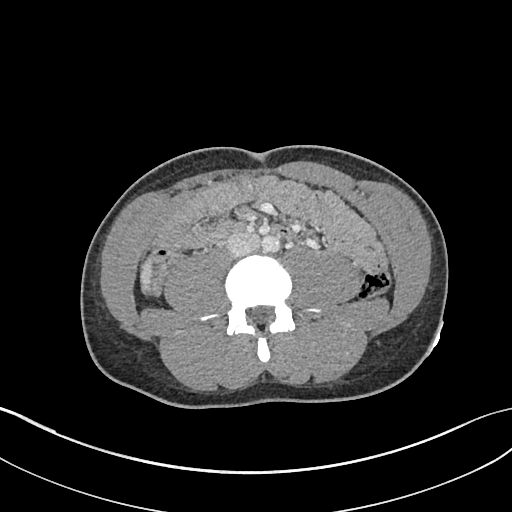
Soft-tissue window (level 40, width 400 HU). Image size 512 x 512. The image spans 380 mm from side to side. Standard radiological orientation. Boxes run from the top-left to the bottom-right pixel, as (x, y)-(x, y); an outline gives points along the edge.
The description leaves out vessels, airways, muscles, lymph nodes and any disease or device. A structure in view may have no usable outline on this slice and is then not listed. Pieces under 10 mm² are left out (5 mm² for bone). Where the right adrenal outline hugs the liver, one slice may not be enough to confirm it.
Axial CT image, 15 y, male, with contrast.
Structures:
Liver at (140, 258)-(149, 294); area 1.6 cm². Large bowel: (149, 247)-(173, 297); (357, 271)-(391, 299); area 8.9 cm². Small bowel at outline (260, 175) (282, 176) (316, 190) (333, 190) (378, 233) (387, 254) (388, 268) (364, 271) (346, 255) (326, 247) (311, 225) (285, 215) (271, 202) (263, 200) (247, 201) (235, 207) (229, 215) (243, 222) (244, 228) (211, 244) (184, 252) (175, 252) (165, 245) (151, 245) (164, 223) (196, 194) (224, 182); (271, 223)-(295, 240); area 56.5 cm². The bone is at (202, 314)-(214, 319); outline (252, 255) (274, 259) (290, 277) (291, 290) (284, 303) (291, 310) (294, 323) (292, 330) (273, 333) (269, 327) (276, 318) (275, 307) (261, 304) (244, 310) (246, 323) (254, 329) (252, 334) (227, 332) (228, 312) (232, 308) (232, 302) (226, 291) (226, 279) (240, 260); (257, 338)-(269, 362); (305, 308)-(319, 312). Body surface (skin): outline (296, 145) (336, 148) (371, 160) (406, 182) (432, 211) (445, 242) (447, 292) (439, 337) (425, 359) (402, 381) (365, 397) (313, 403) (266, 401) (200, 409) (164, 403) (121, 385) (104, 374) (86, 345) (80, 292) (90, 243) (117, 200) (147, 172) (188, 152) (219, 146) (263, 152).